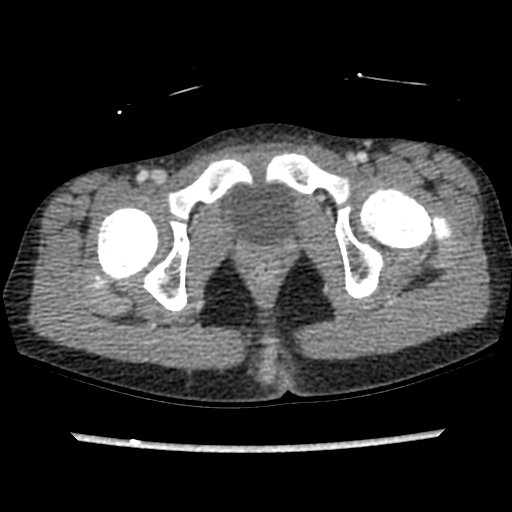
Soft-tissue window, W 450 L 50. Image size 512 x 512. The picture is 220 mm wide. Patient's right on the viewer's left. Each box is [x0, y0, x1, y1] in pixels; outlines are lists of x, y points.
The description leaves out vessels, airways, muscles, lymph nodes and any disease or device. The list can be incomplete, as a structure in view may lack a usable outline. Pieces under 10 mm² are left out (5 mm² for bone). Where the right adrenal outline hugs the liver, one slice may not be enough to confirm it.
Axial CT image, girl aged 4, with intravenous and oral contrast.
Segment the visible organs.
| Organ or tissue | Where |
|---|---|
| Urinary bladder | outline 254,183 278,185 288,193 291,199 293,207 291,229 273,243 240,241 230,233 226,225 225,207 229,197 238,188 |
| Rectum | outline 238,243 263,246 287,246 291,253 290,262 282,280 277,283 254,283 244,279 238,272 234,257 234,249 |
| Right proximal femur | [94, 277, 110, 291]; outline 126,208 140,210 150,218 156,230 156,243 151,257 143,267 129,275 116,278 106,273 100,264 99,238 106,218 112,213 |
| Left proximal femur | outline 384,190 395,190 405,194 425,210 428,217 429,232 421,243 409,247 396,247 376,239 369,232 363,220 364,206 373,195; [433, 216, 451, 241] |
| Other bones | outline 171,221 185,224 185,231 189,242 184,278 186,304 177,311 166,308 143,286 144,278 167,257 173,248 174,234; outline 227,159 235,160 245,166 251,176 251,182 235,182 221,196 210,203 201,200 196,201 187,213 186,219 178,217 170,210 169,195 171,193 178,192 191,185 212,163; outline 284,154 302,155 321,170 345,179 348,184 348,194 345,200 338,203 333,195 324,187 316,187 311,193 303,193 284,181 278,179 268,180 266,178 268,165 273,158; outline 347,206 350,208 348,223 353,236 360,243 367,244 378,252 382,260 375,289 370,294 361,298 353,297 345,288 344,263 335,233 338,211 |
| Skin surface | outline 263,123 291,124 344,136 428,141 455,149 474,161 491,182 510,225 510,303 492,342 461,361 383,387 339,395 285,397 249,403 188,401 133,391 48,365 30,357 20,348 2,304 1,289 32,214 50,192 65,181 96,168 167,154 224,130 |